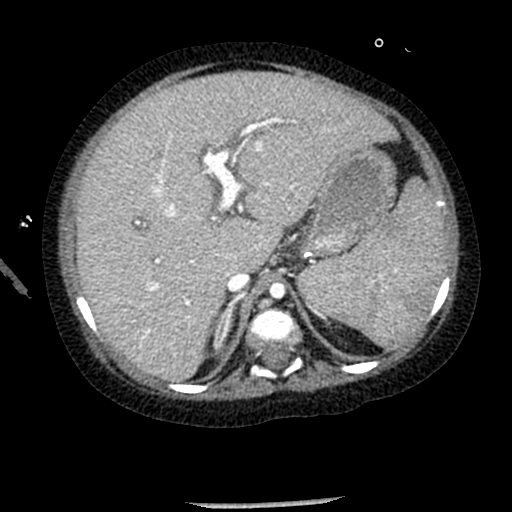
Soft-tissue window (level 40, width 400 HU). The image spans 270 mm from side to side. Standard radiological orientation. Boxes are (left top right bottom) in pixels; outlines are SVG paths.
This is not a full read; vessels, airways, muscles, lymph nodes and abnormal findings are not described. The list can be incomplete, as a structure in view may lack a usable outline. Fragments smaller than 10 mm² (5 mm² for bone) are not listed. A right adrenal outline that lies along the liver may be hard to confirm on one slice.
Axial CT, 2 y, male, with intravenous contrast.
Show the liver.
Outline M235 72L284 74L333 90L385 118L395 129L396 140L355 145L335 156L304 214L281 231L279 240L262 264L255 271H236L227 277L223 301L207 332L195 372L183 380L170 381L133 365L108 340L94 317L77 265L76 221L80 188L90 159L102 139L137 105L171 86Z.
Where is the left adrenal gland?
Outline M305 302H307L312 307L322 313L325 316V319L315 314L306 305Z.
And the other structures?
Spinal canal: (262 344 290 368)
Spleen: outline M415 176L424 182L439 211L446 244L445 269L429 311L418 328L400 343L386 346L363 329L306 300L298 289V277L305 268L353 249L390 214L406 183Z
Stomach: outline M365 145L381 148L395 164L396 195L389 211L351 247L332 255L302 260L299 257L302 236L330 167L342 152Z
Right adrenal gland: outline M243 291H246L245 296L240 298L235 303L232 309L224 342L220 348L215 349L214 336L218 322L229 302Z
Bones: (77 297 95 329); (171 384 205 393); (252 311 292 338); (252 366 274 376); (285 358 301 374); (343 362 376 373); (432 278 448 313); (436 200 443 206)
Skin surface: outline M233 41L302 46L357 68L412 101L430 120L447 146L465 185L473 213L480 258L479 289L471 321L458 347L440 368L416 385L338 414L284 418L233 428L197 427L146 417L110 400L87 381L64 346L46 293L41 252L44 205L64 148L97 101L134 69L181 48Z